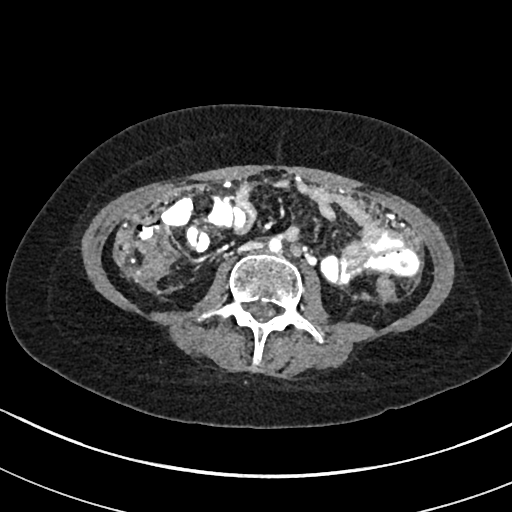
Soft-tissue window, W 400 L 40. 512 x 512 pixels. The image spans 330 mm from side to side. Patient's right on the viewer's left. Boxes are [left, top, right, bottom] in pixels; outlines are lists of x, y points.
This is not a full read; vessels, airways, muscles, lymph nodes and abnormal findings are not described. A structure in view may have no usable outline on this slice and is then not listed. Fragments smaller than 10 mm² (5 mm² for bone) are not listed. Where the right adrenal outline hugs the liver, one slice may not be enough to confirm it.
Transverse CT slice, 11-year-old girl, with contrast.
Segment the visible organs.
- Small intestine: outline 243,182 250,182 253,185 249,201 257,211 253,225 244,234 237,235 229,229 223,229 205,250 196,252 188,246 185,226 183,224 166,225 161,217 166,210 182,198 190,198 193,212 199,215 206,215 210,211 212,197 215,195 233,206 238,187; [274, 179, 288, 187]; [284, 226, 299, 241]; outline 298,181 311,188 349,196 382,227 400,232 420,255 420,272 406,277 369,269 342,286 328,282 320,270 321,260 330,254 339,257 348,243 361,238 357,234 361,228 334,201 329,206 335,218 332,221 326,219 318,204 298,189
- Large intestine: [131, 214, 179, 279]; [376, 274, 394, 297]
- Bones: outline 260,255 285,259 295,267 302,286 295,311 312,325 322,341 306,329 289,323 282,330 273,329 268,333 261,358 255,363 254,333 249,326 239,325 233,314 226,317 219,313 202,316 235,301 229,285 233,269 243,258 with a hole 255,299 262,302 272,301 286,310 282,315 261,324 239,304
- Skin surface: outline 212,104 317,108 360,114 406,130 435,149 473,192 510,266 510,358 468,383 375,417 340,425 279,429 214,427 161,419 92,393 34,360 12,331 4,291 14,254 35,217 74,168 115,134 160,114